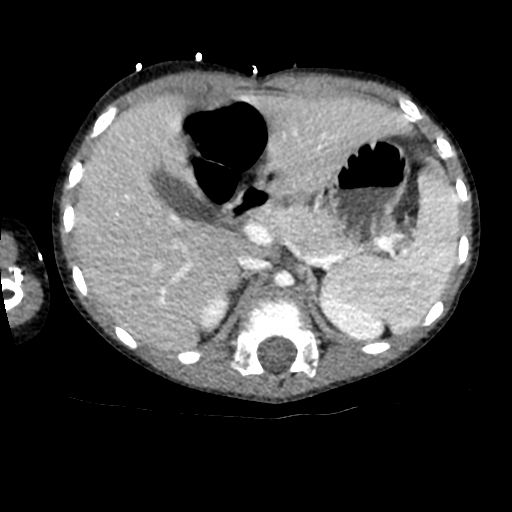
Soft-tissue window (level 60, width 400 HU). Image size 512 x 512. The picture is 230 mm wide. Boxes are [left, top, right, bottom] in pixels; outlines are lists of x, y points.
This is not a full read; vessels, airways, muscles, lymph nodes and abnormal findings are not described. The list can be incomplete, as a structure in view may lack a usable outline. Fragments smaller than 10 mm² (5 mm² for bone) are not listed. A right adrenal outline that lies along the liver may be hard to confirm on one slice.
Transverse CT slice, male aged 5, IV contrast given.
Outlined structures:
Spinal canal at [257, 337, 296, 371]. The liver is at outline 166,95 181,95 194,100 179,119 185,163 193,183 171,168 155,163 147,169 147,185 170,211 183,220 229,230 267,250 261,258 247,254 237,257 239,272 231,287 211,296 197,314 197,341 190,347 173,350 156,347 136,337 107,311 86,277 74,229 80,181 99,139 130,107; outline 246,94 303,100 340,96 364,98 404,117 418,135 366,139 339,161 327,183 309,199 296,199 272,208 288,174 282,166 267,161 270,142 268,121 255,104 238,99. The gallbladder is at outline 154,166 167,168 184,179 217,211 219,215 217,223 214,225 195,223 172,211 155,194 148,183 148,172. Spleen: outline 430,160 438,162 455,192 457,248 447,278 432,305 414,325 396,333 370,311 328,295 323,289 323,281 333,267 353,256 369,254 393,259 413,242 420,202 418,177. Stomach: outline 372,139 392,142 403,150 409,166 408,177 378,232 366,243 352,244 338,230 328,189 347,154 359,144. The pancreas is at outline 295,202 310,210 327,211 332,217 337,232 346,243 352,246 364,246 371,242 379,249 379,252 361,252 350,256 337,253 322,258 300,253 289,240 272,233 266,223 270,212; [380, 217, 397, 235]; [394, 238, 411, 250]. Duodenum at outline 265,164 278,166 283,170 286,178 282,188 265,208 251,213 234,223 230,223 226,217 226,208 237,197 244,186 256,179 261,167. Large intestine at outline 230,101 243,101 255,107 265,119 268,135 263,152 241,175 236,192 225,203 216,205 209,202 190,172 181,120 195,110. The right adrenal gland is at [232, 271, 253, 289]. Left adrenal gland: [306, 266, 317, 303]. Right and left kidneys: [198, 294, 228, 330]; outline 321,293 335,300 364,310 377,317 383,323 383,330 381,334 378,337 366,340 358,339 344,333 326,316 319,300. The bones are at [2, 278, 23, 309]; [63, 206, 74, 231]; [68, 162, 83, 187]; [73, 266, 87, 294]; [92, 108, 115, 136]; [116, 327, 136, 347]; [178, 351, 200, 364]; outline 280,301 294,305 299,313 298,320 301,323 299,328 308,330 313,335 317,350 315,373 310,376 304,371 291,371 297,348 289,338 273,334 264,338 256,348 262,372 243,375 230,364 238,348 238,337 243,331 248,330 251,313 254,309 260,310 263,303 278,304; [362, 342, 389, 354]; [400, 100, 421, 121]; [424, 301, 443, 325]; [437, 137, 453, 157]; [455, 179, 468, 201]; [458, 235, 468, 263]. Skin surface: outline 191,57 213,60 253,74 293,66 331,66 375,72 412,90 449,130 465,157 475,185 479,203 479,250 472,275 451,315 421,348 369,377 306,399 268,404 199,391 146,369 106,341 59,293 53,298 43,324 34,334 23,337 14,331 1,305 1,222 17,222 39,240 45,241 50,231 60,166 93,106 113,85 134,70 157,62.